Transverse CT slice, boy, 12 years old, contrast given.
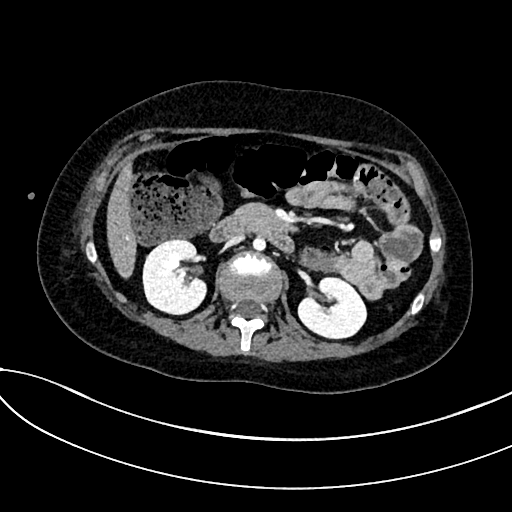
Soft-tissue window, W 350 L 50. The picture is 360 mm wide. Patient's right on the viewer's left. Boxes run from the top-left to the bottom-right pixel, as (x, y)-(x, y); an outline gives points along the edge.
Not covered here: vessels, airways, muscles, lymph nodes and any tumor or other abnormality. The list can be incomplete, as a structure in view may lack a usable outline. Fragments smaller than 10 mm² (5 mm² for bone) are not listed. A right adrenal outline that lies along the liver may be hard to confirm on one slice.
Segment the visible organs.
Liver: (106, 163)-(135, 279). The large intestine is at outline (138, 172) (166, 172) (179, 178) (186, 178) (195, 172) (214, 174) (223, 189) (223, 208) (219, 218) (210, 228) (194, 237) (174, 237) (151, 246) (141, 245) (129, 209) (130, 180); (300, 244)-(338, 273). The right kidney is at outline (170, 240) (186, 240) (196, 250) (193, 257) (180, 259) (179, 265) (173, 272) (186, 282) (198, 278) (207, 284) (203, 300) (194, 309) (182, 314) (167, 313) (151, 305) (146, 298) (143, 286) (143, 267) (148, 254) (158, 245). Small intestine: outline (212, 135) (229, 136) (236, 154) (247, 147) (279, 143) (302, 148) (309, 155) (328, 149) (377, 166) (405, 193) (411, 207) (411, 222) (423, 232) (423, 249) (411, 265) (409, 278) (399, 287) (385, 291) (381, 299) (368, 302) (354, 285) (340, 275) (338, 257) (350, 258) (360, 239) (371, 244) (377, 258) (386, 260) (378, 241) (393, 227) (386, 211) (363, 193) (356, 196) (357, 208) (350, 213) (342, 209) (301, 208) (288, 204) (282, 190) (276, 198) (268, 201) (243, 199) (228, 169) (221, 174) (193, 170) (184, 176) (167, 171) (165, 157) (169, 149) (191, 139). The duodenum is at (209, 215)-(241, 242); (267, 232)-(294, 253). The pancreas is at outline (251, 202) (258, 202) (270, 207) (278, 218) (291, 225) (289, 230) (287, 232) (269, 230) (266, 233) (265, 237) (255, 231) (244, 234) (242, 232) (242, 220) (234, 212) (242, 205). Spinal canal at (237, 300)-(260, 317). Left kidney at outline (328, 276) (340, 278) (347, 282) (357, 292) (365, 305) (366, 318) (357, 332) (349, 337) (338, 339) (324, 337) (310, 330) (298, 315) (298, 305) (306, 296) (313, 297) (324, 307) (336, 303) (332, 296) (318, 288) (319, 281). Bones: (86, 243)-(96, 261); (232, 254)-(270, 274); outline (235, 317) (243, 318) (246, 321) (258, 318) (263, 322) (263, 325) (254, 330) (251, 334) (249, 338) (249, 348) (246, 350) (242, 349) (241, 330) (237, 326) (232, 324) (232, 320); (412, 295)-(423, 313); (430, 239)-(440, 249). Skin surface at outline (208, 80) (252, 82) (358, 98) (393, 115) (421, 140) (443, 170) (461, 204) (473, 265) (473, 289) (467, 321) (456, 342) (438, 361) (418, 373) (379, 387) (337, 395) (316, 395) (245, 381) (177, 379) (121, 363) (89, 347) (60, 319) (40, 280) (36, 246) (46, 201) (64, 166) (99, 126) (122, 110) (166, 90).